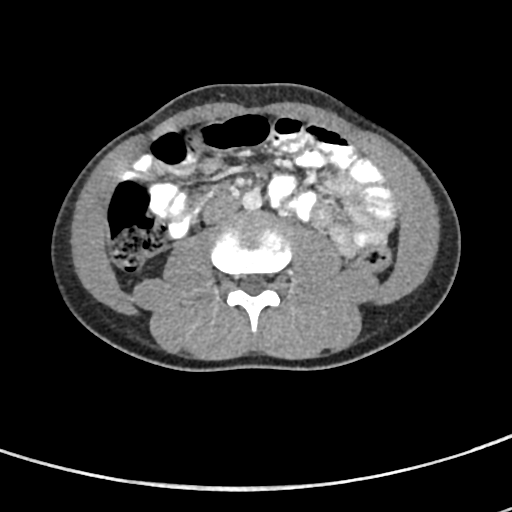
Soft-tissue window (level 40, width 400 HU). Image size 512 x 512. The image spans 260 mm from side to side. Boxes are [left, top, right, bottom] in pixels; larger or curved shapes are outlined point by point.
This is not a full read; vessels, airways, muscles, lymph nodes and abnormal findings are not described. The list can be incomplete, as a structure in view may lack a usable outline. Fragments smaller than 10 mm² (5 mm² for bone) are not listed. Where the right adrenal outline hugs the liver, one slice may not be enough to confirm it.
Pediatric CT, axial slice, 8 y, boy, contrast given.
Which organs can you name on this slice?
Small intestine and large intestine.
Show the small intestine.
Outline 188,148 197,152 219,152 222,156 222,165 218,170 198,175 184,183 183,187 189,195 202,192 220,182 228,181 230,185 205,202 196,221 183,237 171,241 166,219 150,211 151,194 148,187 141,181 124,178 123,175 137,160 147,154 165,166 179,166 186,161 189,155; outline 281,116 306,120 340,133 375,164 387,183 396,211 386,243 365,246 351,257 346,257 322,226 297,221 284,209 274,209 270,205 267,187 272,172 264,165 268,160 274,165 274,172 293,176 301,191 313,192 330,208 341,209 343,206 340,195 324,184 337,173 331,165 299,167 269,145 274,122; about 38.5 cm² on this slice.
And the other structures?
Large intestine: outline 122,180 134,180 146,187 149,193 149,212 163,219 168,229 168,246 147,259 137,273 126,273 114,267 106,246 106,206 114,186; outline 244,113 259,113 269,119 270,132 260,147 239,147 225,152 197,150 187,146 185,159 177,165 165,164 150,152 150,143 166,132 188,131; [351, 246, 391, 273]; about 22.5 cm² on this slice
Skeleton: [212, 232, 291, 273]; outline 236,290 240,290 251,296 257,296 266,290 270,290 277,295 279,302 276,305 266,305 263,307 259,312 257,324 255,328 253,328 249,315 245,308 239,304 231,305 228,303 229,294
Outer skin contour: outline 223,83 293,83 325,92 399,137 432,169 455,209 460,231 460,254 447,295 416,329 371,355 336,367 195,372 159,366 129,355 93,334 71,312 54,278 51,242 58,211 74,180 107,143 169,101 196,88